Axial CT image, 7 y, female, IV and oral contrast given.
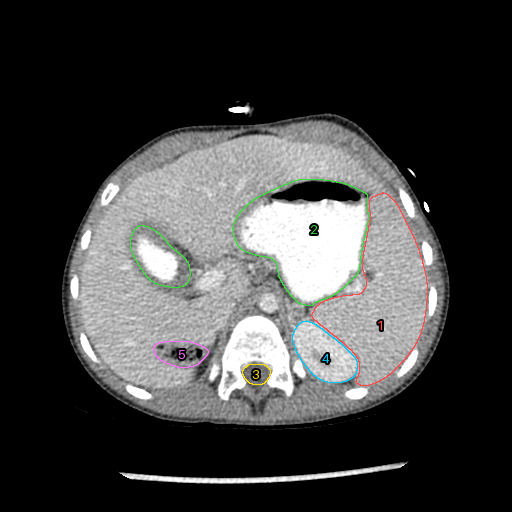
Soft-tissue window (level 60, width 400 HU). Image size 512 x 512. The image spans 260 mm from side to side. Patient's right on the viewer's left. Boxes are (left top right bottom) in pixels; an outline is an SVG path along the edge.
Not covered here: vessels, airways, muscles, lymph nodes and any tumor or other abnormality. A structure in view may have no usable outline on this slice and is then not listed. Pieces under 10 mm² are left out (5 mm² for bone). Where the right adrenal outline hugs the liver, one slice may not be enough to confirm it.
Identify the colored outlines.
1: spleen
2: stomach
3: spinal canal
4: left kidney
5: large intestine
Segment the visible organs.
Liver: outline M252 134L337 147L381 186L365 190L336 179L299 177L267 189L247 201L234 216L230 227L233 252L249 282L244 300L206 345L191 339H162L153 343L151 352L162 364L182 370L195 369L188 382L176 387L156 388L126 381L115 374L96 351L82 322V271L102 217L142 174L187 151Z
Stomach: (130 225 190 287); outline M298 179L342 182L367 194L368 222L359 270L338 292L312 305L298 303L289 294L271 258L242 250L232 229L237 215L249 202Z
Large intestine: (153 341 208 367)
Spinal canal: (242 364 270 384)
Left adrenal gland: (285 298 293 324)
Left kidney: outline M306 320L322 328L355 357L357 370L352 378L342 382L323 381L313 375L304 365L294 348L292 334L296 326Z
Spleen: outline M382 192L398 205L419 249L427 282L426 310L421 333L405 359L383 379L360 385L355 381L359 372L356 356L311 314L320 302L358 294L365 287L362 257L370 219L369 200Z
Bones: (70 276 78 298); (80 334 97 361); (81 230 90 249); (101 183 118 205); (126 385 151 399); (210 364 218 379); outline M249 316L268 319L277 328L289 356L288 365L292 380L289 395L283 389L271 387L267 383L272 369L269 364L259 360H252L240 366L241 375L245 381L242 388H234L227 399L219 395L218 388L222 379V357L225 347L237 324Z; (293 360 305 377); (345 387 367 399); (397 349 417 376); (400 189 414 217); (422 242 432 265); (428 286 437 315)
Skin surface: outline M312 114L341 116L365 131L403 173L439 240L448 273L449 301L443 331L424 369L403 391L376 407L298 427L179 424L141 413L110 395L78 359L68 337L62 310V280L68 252L100 185L134 151L170 130L221 124L241 116L275 121Z